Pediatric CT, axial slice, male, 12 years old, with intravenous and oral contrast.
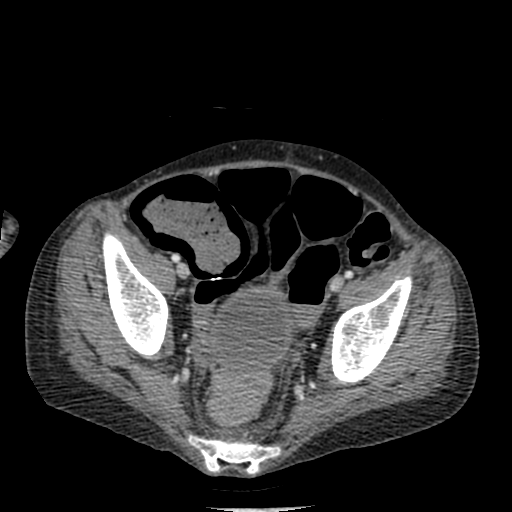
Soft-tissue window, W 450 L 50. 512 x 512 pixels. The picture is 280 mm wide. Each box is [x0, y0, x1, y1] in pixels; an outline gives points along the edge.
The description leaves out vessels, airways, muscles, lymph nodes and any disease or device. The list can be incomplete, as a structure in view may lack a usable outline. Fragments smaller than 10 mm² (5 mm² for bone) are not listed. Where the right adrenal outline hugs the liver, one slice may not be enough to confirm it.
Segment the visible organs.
[{"structure": "large intestine", "location": ["outline 260,167 306,172 345,187 384,213 391,227 393,248 390,256 381,263 351,267 334,276 325,289 316,321 306,328 294,318 282,290 272,285 241,284 215,303 210,330 215,354 231,368 249,373 268,371 273,380 267,400 251,420 220,426 213,424 206,414 205,399 210,376 199,366 191,346 195,292 192,272 180,255 150,243 131,222 127,207 129,201 144,188 177,175"]},
{"structure": "urinary bladder", "location": ["outline 245,289 264,289 277,293 285,302 289,314 291,336 288,348 277,363 264,369 243,369 229,363 214,343 213,323 218,311 232,295"]},
{"structure": "skeleton", "location": ["outline 109,235 121,243 134,267 165,300 165,333 158,350 151,355 140,353 128,343 110,306 104,263 104,240", "outline 192,436 200,438 203,437 207,441 217,440 227,444 253,444 263,448 275,448 278,452 275,455 264,458 258,464 256,471 253,473 248,470 251,464 247,460 233,462 222,458 218,458 216,460 218,468 212,471 207,467 204,455 199,455 191,448 188,440", "outline 404,278 410,281 409,294 393,340 384,356 362,378 356,381 339,379 332,367 333,333 339,319 352,308 377,299 394,282"]},
{"structure": "outer skin contour", "location": ["outline 246,139 299,143 348,158 376,178 414,220 453,254 465,275 473,300 479,361 471,392 450,417 428,429 387,443 339,451 260,477 237,479 202,473 169,453 66,413 51,405 40,393 26,363 24,320 36,260 55,228 76,207 94,196 129,184 204,148"]}]